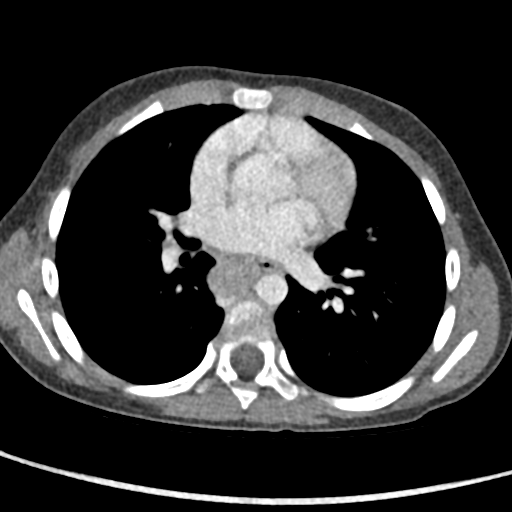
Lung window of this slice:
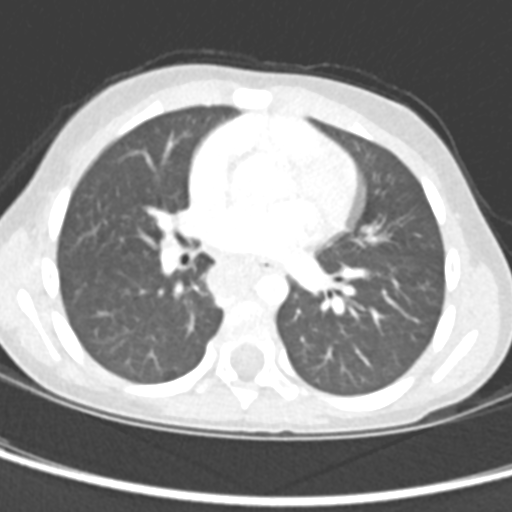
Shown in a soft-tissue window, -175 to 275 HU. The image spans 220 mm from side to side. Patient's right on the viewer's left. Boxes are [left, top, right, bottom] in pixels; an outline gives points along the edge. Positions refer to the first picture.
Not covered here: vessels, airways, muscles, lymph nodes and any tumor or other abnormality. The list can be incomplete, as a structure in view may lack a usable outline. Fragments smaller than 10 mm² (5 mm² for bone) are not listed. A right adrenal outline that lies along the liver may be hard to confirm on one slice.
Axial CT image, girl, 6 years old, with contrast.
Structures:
Right lung: outline 220,105 232,106 238,113 214,127 195,149 187,181 188,205 175,212 148,207 147,212 163,233 159,242 159,261 164,274 169,276 174,271 183,270 186,267 180,259 184,254 191,260 200,253 212,259 212,264 201,277 223,317 217,331 205,345 201,360 192,369 168,381 136,383 96,361 83,347 68,320 56,263 64,217 79,180 108,145 141,123 166,112 190,106; [177, 235, 198, 248]; 57.1 cm²
Heart: outline 262,112 285,114 305,123 338,147 350,160 355,173 351,203 337,230 311,247 287,254 237,253 216,246 201,232 192,203 191,175 208,138 236,118; 34.6 cm²
Spinal canal: [231, 345, 263, 374]
Esophagus: [244, 257, 277, 272]
Left lung: outline 311,120 374,142 394,154 421,185 443,244 445,290 441,314 431,340 402,375 368,393 337,395 307,383 292,366 276,326 276,314 290,291 289,280 314,296 321,294 323,300 319,309 322,312 331,309 340,315 346,309 347,299 356,293 350,281 368,275 364,268 349,265 327,273 316,258 319,250 330,246 337,236 351,229 363,205 365,188 352,156 with a hole 372,224 380,227 376,234 383,238 374,244 363,239 365,235 361,230 364,225; 46.4 cm²
Bones: outline 22,290 29,295 41,329 57,353 57,357 55,358 52,356 44,341 42,334 28,315 21,308 18,302 18,294; [42, 259, 57, 295]; outline 63,190 66,190 68,192 67,203 57,233 54,236 52,236 50,234 48,225 50,212 54,202; outline 55,313 60,315 64,319 73,333 81,350 81,358 79,360 76,360 72,357 60,341 52,320 52,316; outline 156,102 161,106 161,110 159,112 143,119 127,129 123,129 123,127 129,121; outline 228,343 234,344 229,353 229,362 235,373 235,377 230,381 225,381 218,374 218,358 216,357 200,377 184,391 172,395 152,397 133,393 129,389 133,386 164,384 181,378 194,370 201,363 209,346 211,346 216,353 218,353 222,347; [230, 302, 254, 322]; [234, 89, 270, 107]; [234, 388, 255, 406]; outline 267,340 270,341 273,345 274,361 278,370 284,378 297,390 295,396 291,399 284,397 272,386 262,385 258,383 256,380 258,374 264,365 264,354 259,344; [279, 353, 290, 372]; outline 407,379 410,380 410,385 401,395 390,403 376,409 354,411 341,409 333,403 333,401 337,398 357,398 366,396 388,388; [352, 124, 367, 136]; [423, 180, 445, 221]; [434, 308, 455, 349]; outline 471,332 474,332 476,336 469,349 439,380 435,380 434,375 436,372 460,342; [446, 250, 459, 288]
Skin surface: outline 192,65 338,82 405,108 432,131 453,159 497,245 510,262 510,352 480,385 448,405 393,426 313,433 230,431 149,421 74,401 42,385 1,350 1,213 30,183 64,128 92,100 131,78 165,68